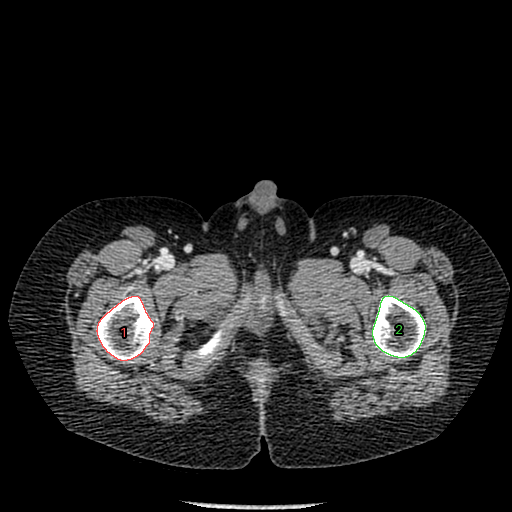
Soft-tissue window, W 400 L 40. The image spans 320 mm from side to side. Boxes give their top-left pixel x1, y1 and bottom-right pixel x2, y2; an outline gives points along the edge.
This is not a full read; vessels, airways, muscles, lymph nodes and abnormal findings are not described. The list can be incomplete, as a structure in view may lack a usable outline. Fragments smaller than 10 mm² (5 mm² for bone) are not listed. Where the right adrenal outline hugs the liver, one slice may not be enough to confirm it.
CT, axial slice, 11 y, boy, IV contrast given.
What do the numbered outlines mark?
1: right proximal femur
2: left proximal femur
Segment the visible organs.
The right proximal femur is at outline [131, 296, 140, 298, 145, 311, 153, 322, 153, 327, 149, 334, 149, 343, 143, 351, 131, 359, 120, 360, 106, 351, 98, 338, 96, 330, 98, 322, 107, 312, 122, 300]. The left proximal femur is at outline [388, 295, 415, 309, 425, 324, 424, 335, 419, 347, 411, 355, 405, 357, 393, 356, 382, 351, 375, 344, 372, 336, 372, 329, 380, 302, 384, 296]. Other bones: x1=200 y1=334 x2=218 y2=354. Skin surface at outline [262, 182, 272, 184, 283, 196, 307, 209, 347, 196, 420, 196, 452, 209, 479, 233, 510, 282, 510, 296, 487, 363, 455, 415, 438, 434, 415, 447, 352, 465, 312, 469, 284, 468, 263, 454, 239, 469, 175, 467, 123, 453, 70, 430, 34, 383, 10, 325, 14, 288, 28, 257, 43, 235, 66, 213, 93, 200, 162, 196, 180, 200, 206, 214].